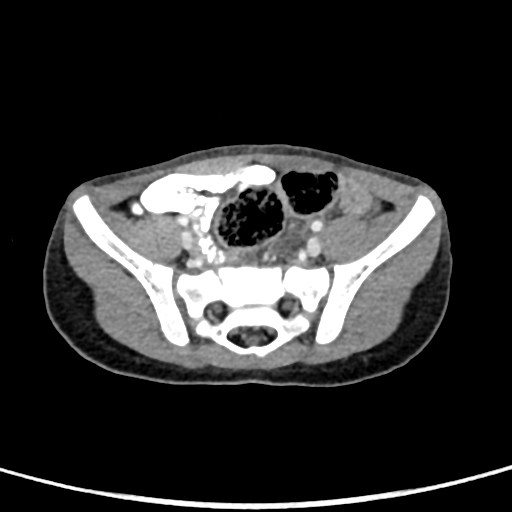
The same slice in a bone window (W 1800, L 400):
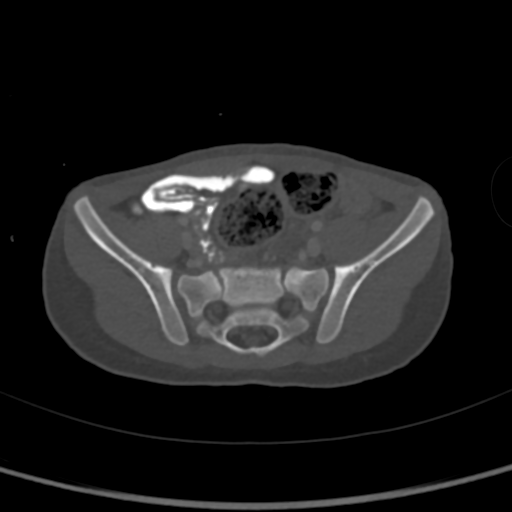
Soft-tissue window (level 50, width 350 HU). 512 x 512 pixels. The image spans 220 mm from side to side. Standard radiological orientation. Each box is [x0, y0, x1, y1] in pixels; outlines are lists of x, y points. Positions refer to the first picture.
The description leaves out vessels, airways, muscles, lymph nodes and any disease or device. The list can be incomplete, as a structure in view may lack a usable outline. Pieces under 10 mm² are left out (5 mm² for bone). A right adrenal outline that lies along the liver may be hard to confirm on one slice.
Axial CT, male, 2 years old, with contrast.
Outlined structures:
- Large bowel: [129, 199, 143, 215]; outline 285,170 336,172 376,196 380,208 366,216 349,215 338,207 316,219 291,215 286,219 285,231 266,247 240,251 221,246 213,233 220,205 247,186 273,183
- Small bowel: outline 249,164 269,167 274,172 273,179 267,183 249,184 222,193 206,189 199,192 202,196 220,198 209,223 209,234 225,252 224,265 210,265 201,257 196,248 192,222 186,214 174,210 156,213 142,202 141,196 146,188 167,174 222,174
- Bone: outline 82,196 87,196 102,221 131,250 153,264 171,268 172,295 185,327 188,339 185,344 178,345 167,338 154,305 141,282 88,235 73,208 74,203; outline 293,266 324,268 329,278 327,290 313,311 305,309 301,299 286,290 268,306 283,320 291,321 301,316 307,320 308,326 263,355 238,353 209,335 198,333 196,328 202,320 211,327 218,326 236,308 222,299 215,299 208,302 201,315 195,318 188,313 186,302 177,290 182,274 195,276 211,270 217,275 223,267 278,267 283,280 with a hole 261,324 269,325 278,332 276,339 266,346 243,349 225,337 237,325; outline 419,196 429,200 434,210 433,216 410,242 368,274 356,290 337,335 326,343 319,343 316,336 333,284 334,266 354,262 376,248 406,218
- Body surface (skin): outline 236,144 288,144 323,150 412,176 436,193 448,223 451,283 441,323 416,356 385,374 339,386 178,385 109,371 85,359 63,339 46,309 43,266 52,228 70,193 99,176 205,148